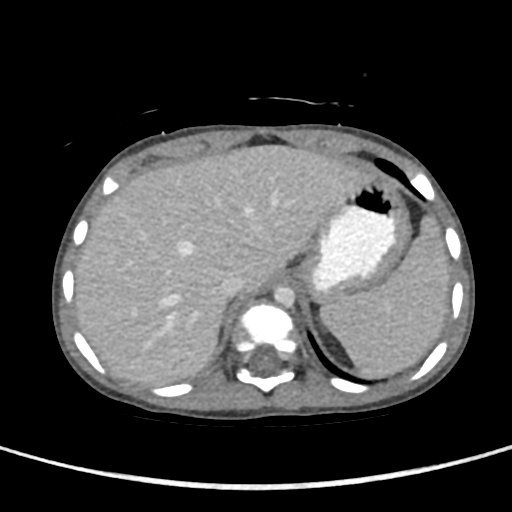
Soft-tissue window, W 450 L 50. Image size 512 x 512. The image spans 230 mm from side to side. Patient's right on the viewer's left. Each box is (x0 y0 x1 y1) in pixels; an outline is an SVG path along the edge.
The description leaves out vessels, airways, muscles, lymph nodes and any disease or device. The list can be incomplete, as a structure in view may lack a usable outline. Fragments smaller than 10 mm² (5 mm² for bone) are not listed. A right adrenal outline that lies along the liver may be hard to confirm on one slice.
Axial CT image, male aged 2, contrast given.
Outlined structures:
- Liver: outline M262 145L306 150L374 177L343 193L300 250L275 272L250 285L237 276L227 277L221 283L226 303L217 341L211 356L199 370L164 381H141L116 373L85 337L77 314L76 268L96 217L117 191L138 176Z
- Vertebral canal: (250 346 280 375)
- Stomach: outline M369 182L388 185L403 199L411 226L407 248L397 265L374 285L333 301L316 302L302 282L300 266L335 203L354 188Z
- Spleen: outline M426 214L435 218L447 255L449 289L443 326L430 349L412 365L389 375L365 377L358 372L349 354L323 322L320 308L386 281L419 236L421 220Z
- Left lung: outline M380 161H384L394 166L404 176L407 184L395 175L385 171L379 165Z
- Bone: (62 271 73 301); (73 221 87 244); outline M76 333H79L86 341L97 358L99 364L103 369V372L96 369L80 351L74 340V336Z; (103 177 117 193); (154 384 191 396); outline M243 369L246 370L252 377H259L264 379L278 376L284 372H291L293 374V377L288 381L278 383L266 391L255 384L244 382L239 379L237 375Z; (238 304 295 352); (331 378 366 392); (411 173 433 199); outline M441 343H445L446 345L443 355L427 372L418 378L413 379V376L420 370L430 354Z; (445 228 460 258); (452 283 462 317)
- Body surface (skin): outline M304 123L352 126L393 142L425 167L451 203L471 257L474 307L467 341L450 370L419 395L381 409L243 421L155 413L112 399L88 384L69 363L58 341L52 313V280L66 226L104 166L139 140L181 128L212 124L270 126Z